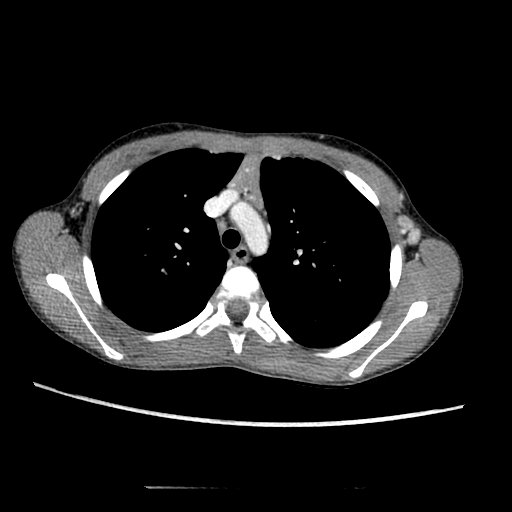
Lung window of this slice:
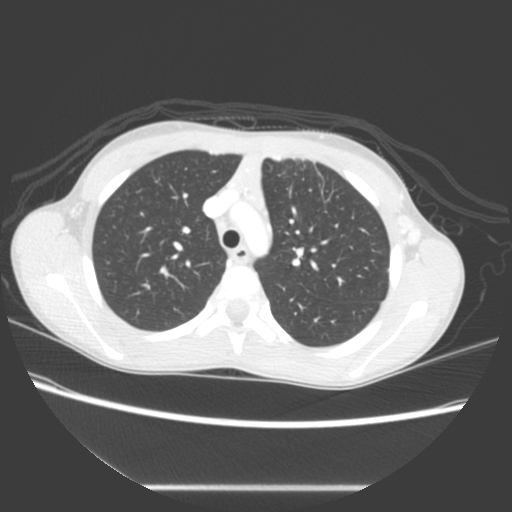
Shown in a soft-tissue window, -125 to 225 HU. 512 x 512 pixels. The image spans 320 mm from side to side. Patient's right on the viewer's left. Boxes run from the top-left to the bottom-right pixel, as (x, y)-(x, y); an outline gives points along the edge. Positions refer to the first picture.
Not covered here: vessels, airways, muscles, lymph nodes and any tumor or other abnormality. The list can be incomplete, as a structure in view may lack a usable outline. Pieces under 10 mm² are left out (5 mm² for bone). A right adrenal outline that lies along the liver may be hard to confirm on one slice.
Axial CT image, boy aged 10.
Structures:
- Spinal canal: (227, 299)-(247, 322)
- Right lung: outline (179, 150) (241, 156) (229, 180) (201, 207) (215, 223) (218, 242) (227, 254) (225, 270) (195, 316) (170, 329) (148, 331) (126, 322) (104, 300) (92, 260) (92, 235) (103, 204) (133, 172) (155, 158)
- Left lung: outline (267, 158) (278, 162) (286, 158) (309, 160) (328, 166) (377, 211) (385, 227) (389, 240) (387, 294) (372, 319) (359, 332) (335, 345) (311, 347) (299, 343) (288, 333) (274, 318) (253, 267) (257, 258) (268, 253) (272, 243) (272, 226) (260, 182) (262, 163) with a hole (294, 247) (304, 249) (298, 266) (291, 262) (297, 256)
- Thymus: outline (245, 155) (256, 155) (260, 158) (259, 191) (264, 206) (261, 210) (254, 205) (249, 197) (243, 191) (238, 188) (228, 188) (227, 186) (229, 181) (240, 167) (243, 157)
- Esophagus: (231, 244)-(249, 263)
- Skeleton: outline (49, 273) (59, 274) (63, 277) (68, 285) (72, 297) (95, 333) (110, 348) (121, 354) (122, 356) (119, 359) (110, 357) (106, 354) (96, 336) (86, 325) (78, 313) (75, 305) (66, 295) (48, 284) (46, 276); outline (84, 257) (86, 257) (90, 261) (93, 268) (93, 273) (100, 298) (99, 303) (93, 298) (85, 280) (83, 270); outline (125, 171) (127, 171) (127, 175) (125, 178) (103, 201) (100, 202) (100, 194) (107, 184) (116, 176); outline (220, 302) (223, 303) (224, 311) (229, 319) (228, 324) (220, 323) (203, 335) (197, 333) (196, 331) (199, 327) (198, 325) (190, 332) (175, 338) (163, 340) (151, 340) (148, 338) (149, 336) (153, 336) (156, 334) (172, 330) (189, 322) (199, 315) (209, 303) (212, 306) (212, 311) (206, 318) (208, 320) (217, 312) (217, 306); (219, 266)-(258, 298); (229, 333)-(243, 352); outline (250, 302) (254, 302) (258, 305) (255, 315) (264, 323) (266, 321) (260, 316) (260, 311) (264, 304) (267, 302) (271, 316) (289, 337) (289, 339) (284, 342) (282, 341) (275, 331) (274, 338) (271, 341) (267, 341) (253, 328) (246, 327) (243, 322) (249, 313); outline (378, 321) (380, 322) (380, 326) (377, 331) (359, 349) (347, 355) (339, 357) (326, 357) (320, 355) (327, 354) (341, 346); outline (346, 171) (356, 175) (369, 186) (378, 199) (377, 204) (374, 204) (369, 200) (348, 179) (345, 173); outline (415, 301) (424, 301) (427, 304) (426, 312) (422, 316) (410, 320) (401, 329) (399, 333) (365, 365) (362, 372) (358, 376) (351, 376) (349, 374) (350, 372) (358, 368) (378, 347) (393, 335) (407, 315) (410, 306); (390, 246)-(401, 286)
- Outer skin contour: outline (166, 122) (243, 132) (332, 134) (375, 154) (400, 180) (419, 214) (453, 246) (461, 262) (461, 293) (441, 334) (418, 357) (395, 371) (369, 383) (340, 389) (289, 383) (228, 367) (173, 373) (125, 371) (101, 363) (63, 340) (34, 313) (20, 289) (12, 258) (16, 232) (32, 213) (64, 198) (89, 164) (113, 141) (138, 128)